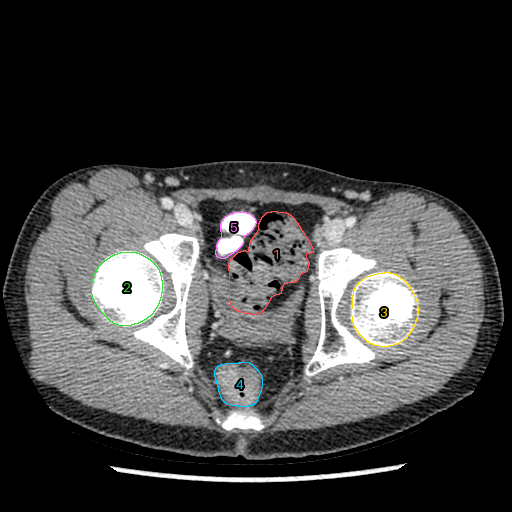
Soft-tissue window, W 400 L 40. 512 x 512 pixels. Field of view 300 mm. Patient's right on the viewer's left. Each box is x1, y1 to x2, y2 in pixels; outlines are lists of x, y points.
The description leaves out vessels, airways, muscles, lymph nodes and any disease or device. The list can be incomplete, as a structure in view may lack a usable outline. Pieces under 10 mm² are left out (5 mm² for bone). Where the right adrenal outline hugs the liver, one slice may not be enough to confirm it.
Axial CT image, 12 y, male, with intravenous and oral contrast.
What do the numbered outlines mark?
1: large intestine
2: right femoral head
3: left femoral head
4: rectum
5: small intestine
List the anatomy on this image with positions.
Small intestine: x1=215 y1=212 x2=256 y2=258. The large intestine is at outline [271, 211, 290, 214, 309, 240, 313, 251, 306, 254, 309, 262, 307, 271, 296, 281, 285, 283, 281, 293, 272, 296, 260, 313, 244, 313, 234, 309, 229, 301, 228, 264, 237, 252, 248, 250, 261, 217]. The urinary bladder is at outline [218, 266, 225, 272, 229, 306, 241, 314, 258, 315, 268, 312, 294, 292, 302, 289, 304, 292, 303, 304, 290, 328, 278, 335, 258, 337, 226, 325, 216, 312, 210, 294, 210, 277]. Rectum: x1=214 y1=362 x2=262 y2=406. The right femoral head is at outline [120, 252, 136, 252, 147, 257, 159, 269, 162, 280, 161, 297, 153, 313, 131, 325, 118, 325, 110, 321, 99, 310, 91, 294, 91, 282, 98, 266, 110, 256]. Left femoral head at outline [384, 272, 396, 274, 408, 284, 417, 301, 418, 314, 412, 330, 405, 339, 393, 345, 379, 346, 369, 343, 358, 333, 352, 322, 351, 308, 353, 290, 358, 282, 367, 276]. The other bones are at outline [165, 234, 194, 237, 198, 244, 198, 255, 191, 274, 185, 307, 184, 324, 187, 349, 192, 362, 190, 367, 186, 367, 159, 348, 137, 338, 133, 333, 147, 327, 161, 315, 168, 314, 176, 305, 172, 273, 167, 271, 144, 247, 146, 243, 158, 240]; x1=222 y1=413 x2=263 y2=430; outline [337, 248, 347, 248, 353, 254, 375, 261, 373, 267, 347, 282, 335, 309, 335, 317, 339, 324, 371, 350, 374, 357, 366, 362, 338, 364, 308, 375, 306, 370, 312, 373, 321, 367, 317, 360, 310, 363, 317, 349, 321, 331, 319, 256, 324, 251]. Skin surface at outline [228, 160, 291, 162, 353, 178, 410, 184, 440, 194, 459, 206, 480, 229, 491, 249, 503, 301, 495, 344, 472, 390, 441, 413, 380, 441, 330, 455, 272, 461, 200, 459, 153, 451, 97, 435, 55, 412, 40, 393, 22, 359, 1, 297, 1, 283, 14, 244, 33, 205, 57, 180, 89, 166, 124, 164, 172, 168].